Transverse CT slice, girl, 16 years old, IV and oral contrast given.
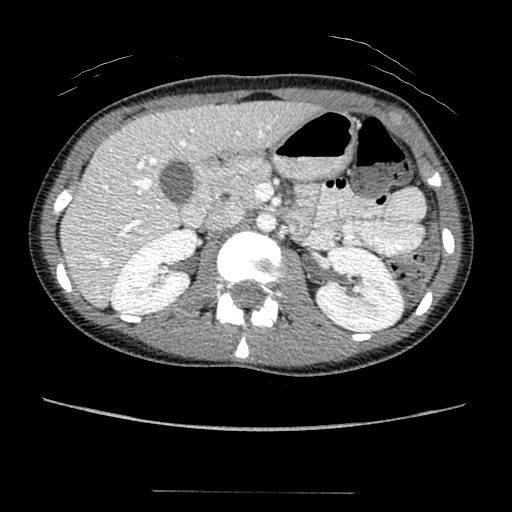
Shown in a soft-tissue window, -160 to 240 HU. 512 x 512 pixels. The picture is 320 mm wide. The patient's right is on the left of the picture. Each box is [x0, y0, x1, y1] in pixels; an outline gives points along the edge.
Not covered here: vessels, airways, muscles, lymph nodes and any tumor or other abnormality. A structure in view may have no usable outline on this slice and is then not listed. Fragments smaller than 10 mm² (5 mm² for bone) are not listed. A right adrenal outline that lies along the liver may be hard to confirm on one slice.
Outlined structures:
| Structure | Location |
|---|---|
| Spinal canal | [231, 280, 263, 307] |
| Liver | outline 245,101 300,102 320,106 320,109 265,147 231,148 197,159 173,156 165,160 157,170 157,187 177,211 179,224 145,242 122,264 104,307 92,304 80,292 68,269 60,246 60,229 98,146 126,124 148,114; about 76.7 cm² on this slice |
| Gallbladder | [159, 158, 195, 205]; about 5.4 cm² on this slice |
| Stomach | outline 326,110 340,112 348,116 354,124 355,136 349,165 337,175 314,181 297,181 278,175 271,162 272,148 307,119; about 17.7 cm² on this slice |
| Pancreas | outline 265,162 270,164 271,173 267,178 259,181 253,190 254,195 264,203 262,208 245,208 216,203 214,199 215,181 220,178 257,171; about 6.2 cm² on this slice |
| Duodenum | outline 236,150 258,150 263,154 263,162 255,169 224,175 214,179 211,182 211,206 205,219 198,226 183,226 181,223 181,213 192,199 196,190 198,184 197,169 200,160 212,154; about 9.7 cm² on this slice |
| Small intestine | outline 337,177 345,178 355,195 369,201 408,186 417,188 426,203 420,222 425,229 420,243 410,251 384,255 354,244 338,244 318,250 295,242 278,216 281,208 292,203 293,185 313,184; about 32.6 cm² on this slice |
| Large intestine | outline 370,115 385,124 404,150 412,167 411,177 406,184 392,186 375,198 360,196 351,184 358,129 364,118; outline 432,220 435,223 437,238 440,243 439,259 420,299 414,307 408,309 405,306 404,295 387,264 387,260 391,257 408,254 418,248 424,240; about 22.7 cm² on this slice |
| Right kidney | outline 178,229 190,229 195,232 195,248 185,259 165,265 170,270 186,273 189,277 187,287 169,305 153,313 130,315 116,311 112,307 110,295 127,261 156,238; about 18.7 cm² on this slice |
| Left kidney | outline 341,246 354,246 371,252 385,265 403,299 401,315 391,326 371,332 347,329 330,320 318,307 316,293 323,284 348,284 346,277 336,272 327,259 332,248; about 21.1 cm² on this slice |
| Skeleton | [54, 191, 71, 211]; [56, 264, 71, 291]; [120, 315, 140, 321]; [217, 231, 281, 284]; [217, 293, 243, 324]; [235, 338, 248, 357]; [251, 297, 277, 327]; [262, 286, 271, 292]; [352, 333, 370, 341]; [416, 292, 431, 315]; [428, 173, 440, 185]; [442, 229, 454, 253] |
| Outer skin contour | outline 214,74 321,74 350,78 396,94 420,116 463,187 473,228 473,254 463,289 445,317 421,341 381,363 319,377 290,377 241,367 181,367 140,359 107,347 78,329 54,304 34,269 28,227 38,190 62,147 90,117 117,100 168,82 |